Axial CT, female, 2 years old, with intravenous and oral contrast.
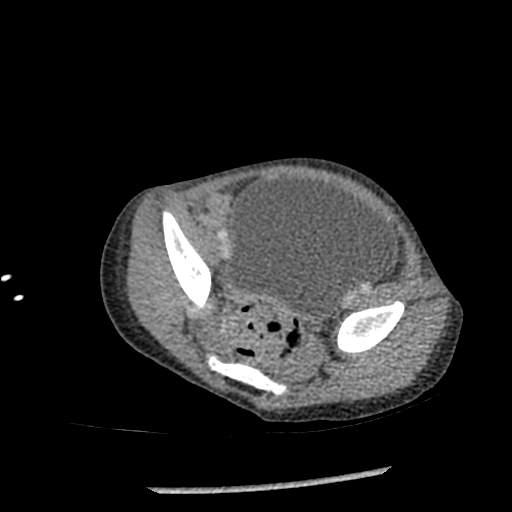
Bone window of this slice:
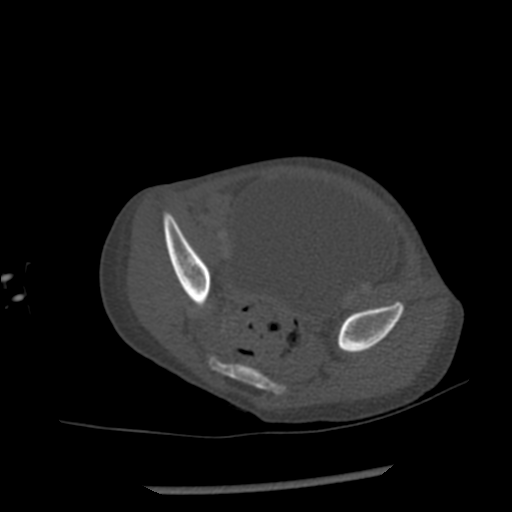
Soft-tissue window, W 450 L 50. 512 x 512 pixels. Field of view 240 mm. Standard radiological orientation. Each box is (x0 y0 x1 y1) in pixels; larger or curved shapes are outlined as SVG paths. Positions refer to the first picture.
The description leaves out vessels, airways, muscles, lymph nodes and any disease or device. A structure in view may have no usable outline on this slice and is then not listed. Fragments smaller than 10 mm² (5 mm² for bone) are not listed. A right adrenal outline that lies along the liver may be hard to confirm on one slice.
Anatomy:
| Organ or tissue | Where |
|---|---|
| Rectum | outline M236 291L275 299L289 306L299 316L320 346L319 358L308 372L288 375L273 371L230 350L224 330V307L228 297Z; 12.8 cm² |
| Urinary bladder | outline M272 177L308 178L323 182L370 207L386 222L396 239L395 257L387 274L375 281L350 287L326 313L308 311L279 295L236 285L229 272L233 259L229 226L233 206L250 185Z; 37.4 cm² |
| Bones | outline M167 212L173 216L182 233L210 272V289L202 306H199L188 297L175 276L164 238L163 217Z; outline M212 356H214L222 363L247 365L258 370L271 381L279 385L280 384L285 386V389L281 393L276 394L272 390L258 388L250 383L230 377L228 375L212 369L208 362Z; (337 301 403 352) |
| Skin surface | outline M292 157L336 162L362 173L382 187L410 220L459 305L461 327L447 369L433 387L405 405L344 421H267L191 383L137 351L120 335L106 311L100 286L104 245L120 212L135 196L163 184Z |